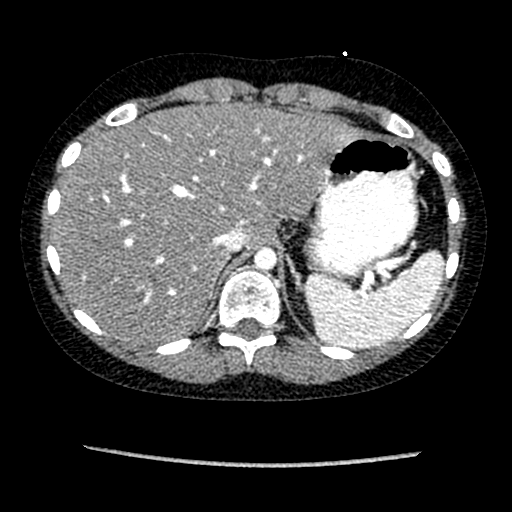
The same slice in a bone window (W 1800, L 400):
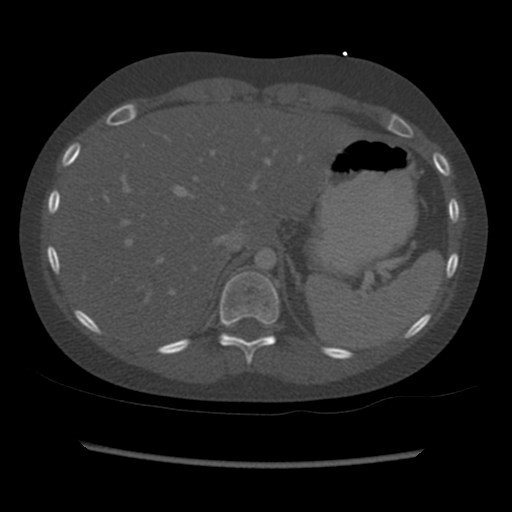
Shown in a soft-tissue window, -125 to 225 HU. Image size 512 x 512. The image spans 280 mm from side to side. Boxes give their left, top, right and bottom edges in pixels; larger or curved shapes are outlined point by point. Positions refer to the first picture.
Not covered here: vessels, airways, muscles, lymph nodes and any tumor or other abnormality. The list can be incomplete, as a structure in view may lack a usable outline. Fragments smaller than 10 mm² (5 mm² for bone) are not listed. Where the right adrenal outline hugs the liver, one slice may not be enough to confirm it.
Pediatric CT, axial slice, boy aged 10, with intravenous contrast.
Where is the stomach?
Outline (358, 136) (387, 140) (412, 154) (416, 165) (418, 216) (413, 232) (397, 250) (359, 275) (341, 277) (311, 267) (304, 258) (303, 245) (312, 228) (328, 162) (339, 146).
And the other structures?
Liver: outline (198, 104) (260, 106) (329, 120) (359, 132) (342, 141) (328, 155) (317, 193) (306, 213) (278, 215) (268, 237) (241, 247) (229, 256) (203, 315) (190, 329) (160, 343) (128, 341) (105, 330) (77, 304) (66, 288) (53, 237) (62, 186) (80, 155) (104, 133) (154, 112)
Spinal canal: left=234, top=320, right=260, bottom=338
Left adrenal gland: outline (286, 253) (299, 274) (303, 287) (303, 291) (300, 293) (295, 293) (296, 284) (285, 257)
Spleen: outline (430, 250) (437, 250) (443, 257) (437, 289) (427, 308) (396, 336) (376, 346) (352, 348) (330, 344) (317, 334) (304, 296) (306, 281) (311, 274) (332, 277) (355, 294) (363, 295) (393, 280)
Bones: left=46, top=246, right=60, bottom=273; left=47, top=190, right=60, bottom=213; left=62, top=142, right=80, bottom=166; left=74, top=309, right=101, bottom=334; left=106, top=103, right=136, bottom=125; left=157, top=339, right=189, bottom=354; outline (248, 271) (259, 273) (273, 285) (279, 300) (277, 304) (278, 316) (273, 323) (267, 326) (253, 316) (242, 317) (233, 325) (227, 326) (220, 321) (219, 306) (222, 292) (231, 277); outline (223, 333) (240, 337) (246, 341) (251, 341) (261, 336) (272, 335) (275, 338) (275, 342) (271, 345) (263, 345) (257, 347) (253, 352) (251, 361) (247, 363) (244, 351) (241, 348) (236, 345) (222, 345) (220, 343) (219, 337); left=322, top=346, right=352, bottom=359; outline (392, 114) (395, 114) (402, 119) (411, 128) (413, 133) (410, 137) (401, 136) (387, 128); left=404, top=313, right=430, bottom=337; left=432, top=152, right=450, bottom=175; left=445, top=253, right=458, bottom=277; left=448, top=198, right=459, bottom=222
Skin surface: outline (181, 52) (248, 58) (351, 56) (400, 75) (436, 108) (473, 167) (485, 206) (487, 233) (481, 274) (467, 312) (449, 341) (427, 363) (398, 381) (343, 397) (280, 402) (209, 401) (157, 395) (117, 385) (80, 366) (54, 341) (34, 305) (20, 247) (20, 218) (32, 169) (58, 126) (105, 79) (135, 62)